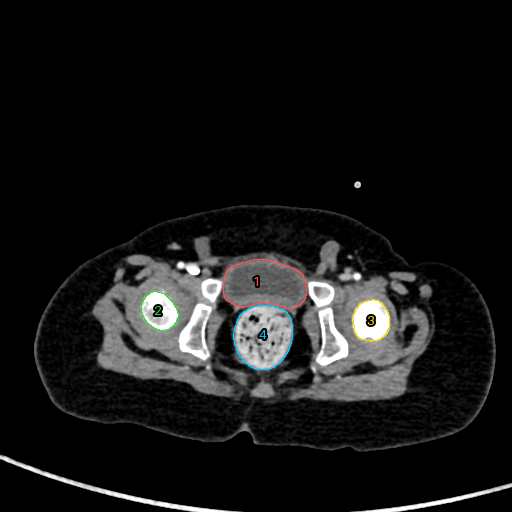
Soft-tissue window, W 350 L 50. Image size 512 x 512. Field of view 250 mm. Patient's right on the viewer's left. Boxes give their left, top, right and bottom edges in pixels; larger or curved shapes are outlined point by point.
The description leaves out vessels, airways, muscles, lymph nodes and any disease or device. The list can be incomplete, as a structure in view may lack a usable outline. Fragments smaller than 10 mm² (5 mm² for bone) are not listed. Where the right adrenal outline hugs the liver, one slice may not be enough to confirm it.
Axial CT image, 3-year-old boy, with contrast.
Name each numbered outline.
1: bladder
2: head of the right femur
3: upper left femur
4: rectum
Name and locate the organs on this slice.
Bladder: outline (253, 259) (271, 260) (298, 270) (305, 281) (304, 300) (293, 308) (263, 302) (241, 307) (226, 300) (223, 294) (226, 270) (233, 265). Rectum at outline (257, 305) (269, 305) (283, 309) (289, 315) (292, 323) (292, 339) (289, 349) (283, 359) (269, 369) (255, 369) (245, 363) (239, 356) (233, 339) (233, 331) (239, 315) (248, 308). The head of the right femur is at left=141, top=291, right=178, bottom=330. Upper left femur at left=353, top=299, right=389, bottom=341. The remaining bones are at outline (199, 303) (209, 306) (211, 308) (210, 314) (203, 328) (203, 340) (209, 353) (204, 359) (188, 351) (182, 351) (179, 346) (180, 333) (189, 323) (195, 307); left=201, top=279, right=220, bottom=301; left=308, top=282, right=333, bottom=306; outline (326, 308) (331, 309) (334, 327) (347, 342) (348, 351) (344, 357) (336, 359) (325, 365) (322, 365) (317, 361) (318, 355) (323, 344) (322, 327) (319, 312). Body surface (skin) at outline (247, 204) (288, 205) (338, 212) (375, 230) (410, 260) (440, 262) (465, 274) (485, 300) (495, 337) (493, 377) (476, 416) (459, 431) (425, 443) (381, 451) (322, 451) (267, 446) (245, 437) (213, 443) (196, 442) (133, 425) (86, 421) (56, 406) (40, 379) (34, 357) (34, 340) (46, 305) (68, 275) (88, 259) (165, 220).